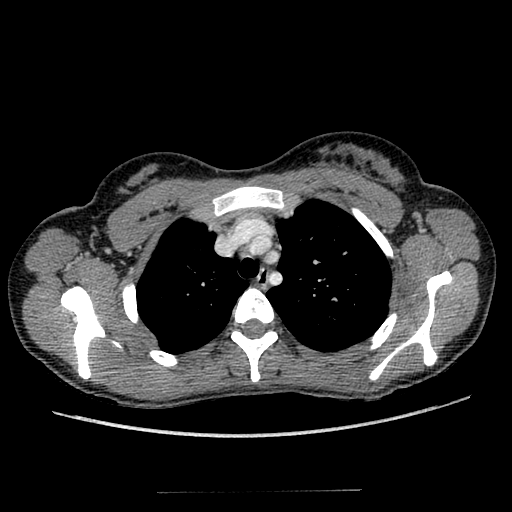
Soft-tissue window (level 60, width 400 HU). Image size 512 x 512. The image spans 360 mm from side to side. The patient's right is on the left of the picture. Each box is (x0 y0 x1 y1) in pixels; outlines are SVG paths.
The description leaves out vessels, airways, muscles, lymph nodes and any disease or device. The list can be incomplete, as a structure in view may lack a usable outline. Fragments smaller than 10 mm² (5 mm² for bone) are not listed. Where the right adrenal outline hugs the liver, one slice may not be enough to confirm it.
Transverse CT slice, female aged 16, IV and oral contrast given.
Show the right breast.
Outline M149 153H171L191 158L209 167L214 172L216 179L176 178L158 181L121 203L100 202L94 198L99 185L112 170L131 158Z.
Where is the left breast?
Outline M342 131L376 136L401 149L412 160L423 182L422 206L411 212L386 186L340 167L269 164L310 138Z.
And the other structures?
- Spinal canal: (242 319 264 336)
- Right lung: outline M180 221L203 228L212 238L214 253L232 262L244 286L226 323L214 336L195 347L171 352L163 348L156 333L143 319L138 307V287L162 237Z
- Left lung: outline M314 200L349 215L376 244L390 275L385 315L376 329L362 339L331 350L316 349L302 342L287 327L267 295L284 280L279 268L282 257L280 225L291 219L299 207Z
- Esophagus: (257 268 267 285)
- Bones: outline M76 286L83 289L89 296L94 313L97 317L96 319L104 331L102 337L95 336L89 342L87 360L89 362L90 376L87 378L82 377L78 373V360L73 341V334L77 324L74 320L75 314L61 304L62 295Z; (114 342 120 347); (122 285 137 322); (150 350 176 366); (213 186 283 215); outline M234 331L240 332L249 339H259L269 331H273L277 335L276 340L268 346L258 358L257 370L260 376L257 381H252L251 379L250 364L246 353L231 338V335Z; (235 288 273 323); outline M354 209L360 211L383 235L391 248V255H388L384 252L372 235L355 217L353 213Z; outline M444 271L449 272L452 280L450 283L440 286L435 292L434 317L429 329L430 344L436 355L435 361L430 365L424 363L423 346L419 342H412L404 346L390 358L376 379H371V372L396 348L406 342L425 321L429 309V298L426 284L432 276L440 274Z; outline M392 314L396 316V320L392 330L386 339L378 347L372 348L375 333L386 319Z
- Skin surface: outline M340 131L373 134L398 146L426 180L460 196L474 210L489 234L495 253V282L487 316L472 346L448 369L431 379L370 401L271 393L146 409L80 393L59 380L25 349L14 328L8 301V276L12 262L26 238L43 220L60 210L85 203L114 168L136 156L152 152L184 154L226 169L250 168L268 162L314 136Z